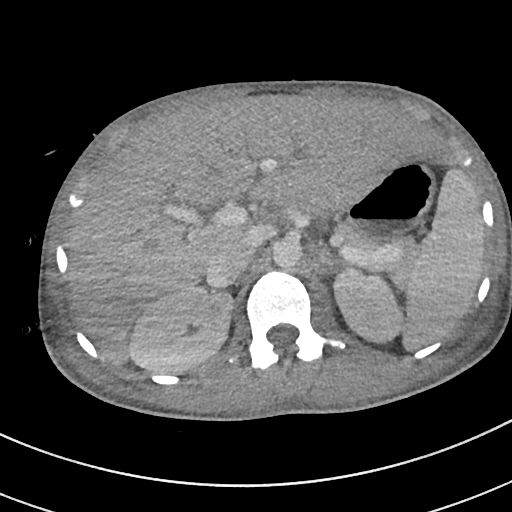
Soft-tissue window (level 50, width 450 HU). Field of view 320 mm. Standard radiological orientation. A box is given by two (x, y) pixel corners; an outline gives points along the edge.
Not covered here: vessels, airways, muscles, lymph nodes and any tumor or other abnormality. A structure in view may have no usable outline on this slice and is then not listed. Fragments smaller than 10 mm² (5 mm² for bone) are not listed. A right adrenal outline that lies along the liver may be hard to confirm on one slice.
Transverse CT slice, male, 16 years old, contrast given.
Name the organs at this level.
Liver, right kidney, spinal canal, left kidney, stomach, pancreas and spleen.
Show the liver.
Outline (276, 95) (352, 97) (399, 106) (418, 117) (448, 144) (454, 162) (439, 164) (419, 158) (401, 161) (384, 171) (344, 207) (325, 213) (312, 214) (276, 203) (241, 198) (238, 205) (252, 219) (243, 233) (253, 256) (236, 279) (229, 285) (215, 287) (207, 282) (204, 275) (193, 285) (158, 296) (136, 315) (129, 328) (127, 361) (122, 364) (108, 361) (78, 321) (70, 283) (72, 232) (92, 184) (118, 150) (158, 116) (209, 102).
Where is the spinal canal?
Outline (279, 324) (289, 324) (294, 327) (296, 331) (296, 336) (294, 341) (290, 345) (279, 346) (270, 340) (268, 335) (269, 332).
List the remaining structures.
- Right kidney: outline (198, 285) (209, 293) (226, 291) (233, 300) (227, 336) (219, 350) (200, 366) (182, 371) (161, 372) (134, 363) (129, 354) (129, 339) (136, 318) (165, 294)
- Left kidney: outline (347, 269) (359, 270) (367, 276) (378, 277) (388, 285) (402, 316) (402, 329) (395, 337) (383, 343) (369, 341) (355, 332) (347, 323) (333, 290) (335, 277)
- Stomach: outline (410, 161) (423, 162) (436, 177) (435, 193) (424, 220) (417, 227) (386, 239) (370, 238) (354, 231) (345, 214) (348, 206) (389, 170)
- Pancreas: outline (408, 236) (410, 236) (415, 243) (415, 253) (407, 283) (405, 287) (402, 290) (400, 290) (396, 286) (391, 274) (404, 256) (405, 239)
- Spleen: outline (451, 168) (459, 168) (467, 175) (477, 197) (483, 226) (479, 280) (468, 308) (444, 335) (429, 345) (409, 349) (403, 342) (408, 285) (418, 245) (433, 229) (442, 181)
- Skeleton: (56, 246)-(67, 272); (70, 195)-(81, 206); (77, 333)-(96, 356); (152, 375)-(178, 384); outline (272, 271) (286, 273) (303, 285) (309, 299) (310, 325) (326, 341) (322, 345) (321, 354) (306, 361) (297, 355) (299, 347) (295, 341) (299, 335) (298, 328) (290, 323) (277, 323) (266, 332) (266, 339) (273, 346) (272, 351) (278, 358) (263, 369) (252, 365) (252, 330) (247, 306) (253, 287) (262, 276); (329, 340)-(344, 348); (415, 343)-(439, 358); (478, 278)-(489, 300); (483, 202)-(492, 225)
- Outer skin contour: outline (261, 80) (376, 82) (416, 92) (445, 109) (480, 147) (510, 202) (510, 324) (483, 358) (456, 377) (418, 395) (362, 411) (290, 413) (242, 421) (200, 421) (139, 413) (91, 395) (57, 368) (37, 328) (42, 238) (60, 185) (91, 140) (133, 108) (199, 86)